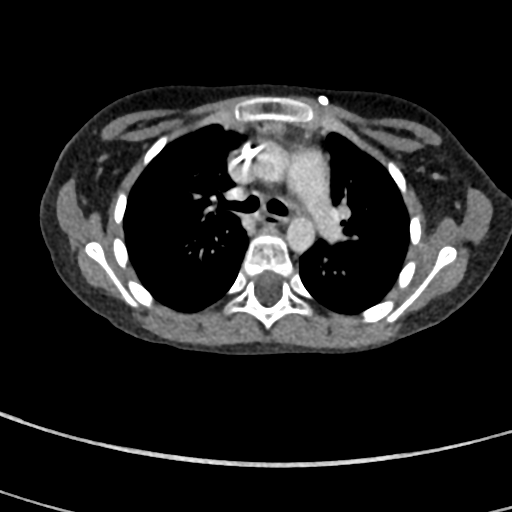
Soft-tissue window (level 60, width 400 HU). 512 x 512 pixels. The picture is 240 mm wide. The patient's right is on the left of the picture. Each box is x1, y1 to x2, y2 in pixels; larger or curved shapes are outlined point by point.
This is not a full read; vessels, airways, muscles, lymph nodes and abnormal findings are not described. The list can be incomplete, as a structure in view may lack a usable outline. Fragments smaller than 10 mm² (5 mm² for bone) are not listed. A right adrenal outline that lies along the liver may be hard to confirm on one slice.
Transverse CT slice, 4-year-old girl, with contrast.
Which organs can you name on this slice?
Right lung, spinal canal, thymus, esophagus and left lung.
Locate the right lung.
Outline [208, 126, 220, 126, 224, 132, 232, 132, 237, 138, 230, 144, 223, 160, 228, 183, 218, 186, 214, 182, 215, 191, 207, 196, 209, 202, 201, 211, 199, 220, 204, 222, 209, 214, 216, 216, 219, 208, 224, 208, 239, 221, 247, 245, 229, 288, 208, 305, 194, 311, 183, 311, 157, 299, 138, 276, 126, 244, 124, 215, 130, 193, 148, 165, 169, 144] with a hole [186, 189, 202, 193, 204, 197, 192, 202].
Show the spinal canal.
At x1=254 y1=273 x2=281 y2=304.
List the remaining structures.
- Thymus: x1=260 y1=122 x2=285 y2=134
- Esophagus: x1=262 y1=215 x2=282 y2=226
- Left lung: outline [331, 134, 344, 138, 384, 168, 401, 197, 409, 221, 405, 254, 391, 286, 378, 301, 353, 313, 335, 311, 319, 301, 300, 276, 300, 259, 320, 241, 334, 248, 360, 239, 355, 232, 346, 231, 352, 217, 347, 185, 343, 184, 343, 194, 337, 202, 332, 198, 332, 154, 326, 142] with a hole [323, 255, 336, 262, 326, 265, 324, 278, 318, 267]
- Skeleton: outline [91, 242, 96, 242, 100, 245, 106, 263, 136, 305, 130, 304, 125, 299, 106, 270, 86, 252, 85, 247]; x1=114 y1=194 x2=125 y2=222; x1=114 y1=239 x2=127 y2=267; x1=129 y1=281 x2=151 y2=305; x1=144 y1=138 x2=166 y2=162; outline [250, 282, 253, 284, 253, 294, 255, 298, 263, 307, 270, 308, 281, 299, 283, 285, 286, 283, 290, 292, 304, 303, 310, 312, 308, 314, 294, 312, 285, 313, 268, 327, 260, 319, 246, 311, 234, 311, 226, 314, 224, 312, 226, 306, 240, 296, 246, 290, 247, 285]; x1=230 y1=273 x2=245 y2=292; x1=236 y1=98 x2=311 y2=121; x1=244 y1=236 x2=290 y2=275; x1=291 y1=277 x2=309 y2=297; x1=364 y1=301 x2=392 y2=322; outline [446, 246, 452, 247, 456, 251, 454, 259, 441, 267, 435, 273, 417, 297, 394, 320, 388, 321, 388, 317, 398, 309, 428, 277, 434, 268, 441, 249]; x1=388 y1=163 x2=405 y2=190; x1=399 y1=262 x2=414 y2=287; x1=410 y1=217 x2=420 y2=244
- Outer skin contour: outline [257, 83, 386, 93, 417, 104, 441, 121, 493, 180, 510, 192, 510, 246, 480, 288, 440, 322, 388, 345, 348, 354, 227, 355, 180, 349, 130, 335, 78, 299, 56, 271, 40, 226, 44, 190, 70, 138, 101, 109, 140, 90, 179, 84]